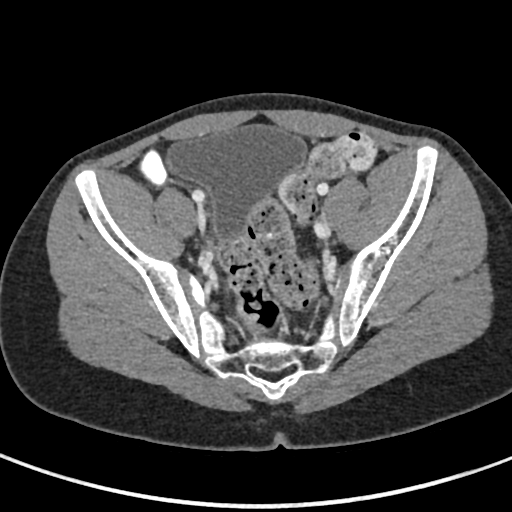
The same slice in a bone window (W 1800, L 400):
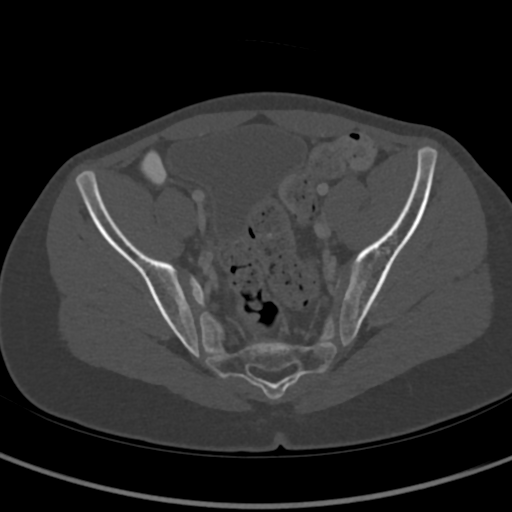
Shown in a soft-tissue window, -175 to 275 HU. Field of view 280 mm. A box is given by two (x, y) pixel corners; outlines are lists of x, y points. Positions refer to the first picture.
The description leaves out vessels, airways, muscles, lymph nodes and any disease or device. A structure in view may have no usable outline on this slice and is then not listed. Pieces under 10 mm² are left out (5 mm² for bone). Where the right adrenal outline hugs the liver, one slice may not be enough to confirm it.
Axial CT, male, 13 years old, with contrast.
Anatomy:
The large intestine is at (139, 149)-(169, 187); outline (351, 130) (366, 133) (377, 144) (378, 153) (372, 167) (367, 171) (349, 172) (337, 179) (319, 181) (315, 185) (317, 211) (313, 220) (305, 227) (295, 219) (291, 220) (297, 254) (301, 258) (312, 256) (319, 268) (317, 299) (311, 308) (304, 311) (287, 309) (275, 332) (257, 338) (248, 331) (238, 313) (215, 243) (219, 239) (242, 238) (252, 213) (275, 193) (287, 177) (297, 174) (305, 166) (315, 145). Urinary bladder at outline (249, 124) (272, 125) (301, 138) (307, 147) (306, 156) (302, 166) (286, 175) (250, 212) (241, 236) (217, 237) (209, 191) (200, 183) (172, 173) (166, 166) (165, 155) (175, 142). Bones: outline (85, 170) (94, 173) (105, 207) (122, 233) (146, 255) (174, 267) (199, 337) (200, 316) (204, 312) (220, 325) (220, 344) (229, 353) (261, 342) (312, 346) (320, 340) (327, 322) (331, 320) (333, 335) (330, 341) (335, 352) (328, 367) (321, 372) (312, 371) (300, 376) (281, 396) (272, 399) (243, 377) (220, 376) (207, 363) (208, 354) (201, 343) (198, 345) (199, 354) (194, 355) (163, 318) (140, 273) (105, 240) (94, 224) (76, 184) (77, 176) with a hole (258, 364) (266, 368) (295, 364) (299, 368) (294, 374) (271, 383) (248, 372) (250, 367); (190, 278)-(203, 304); outline (425, 146) (433, 148) (437, 156) (421, 220) (396, 256) (355, 336) (344, 344) (340, 338) (340, 316) (354, 260) (365, 247) (383, 235) (399, 215) (412, 187) (418, 151). The skin surface is at outline (248, 92) (314, 96) (434, 128) (458, 142) (510, 196) (510, 395) (458, 417) (388, 439) (327, 449) (282, 448) (237, 453) (170, 447) (91, 429) (47, 413) (18, 388) (1, 363) (1, 259) (50, 179) (72, 157) (87, 148) (187, 106).